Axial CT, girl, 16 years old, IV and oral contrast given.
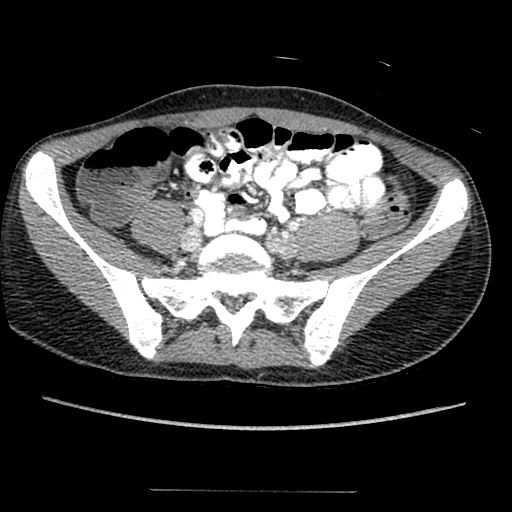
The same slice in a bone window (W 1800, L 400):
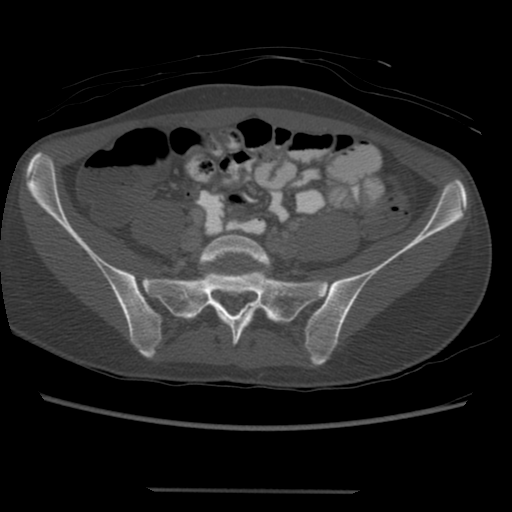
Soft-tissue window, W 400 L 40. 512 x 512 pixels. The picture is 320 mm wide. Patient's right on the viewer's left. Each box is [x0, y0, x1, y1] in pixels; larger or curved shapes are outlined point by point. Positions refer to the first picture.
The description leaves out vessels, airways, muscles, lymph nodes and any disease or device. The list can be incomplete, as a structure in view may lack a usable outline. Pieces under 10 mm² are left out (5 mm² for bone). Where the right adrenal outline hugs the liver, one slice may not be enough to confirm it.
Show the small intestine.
Outline 249,116 285,128 345,133 369,141 381,156 383,195 356,214 327,207 308,215 295,213 292,207 289,218 282,223 267,209 269,199 253,189 248,193 257,200 257,204 252,207 245,205 241,212 247,218 262,218 268,225 265,232 260,235 229,230 204,236 203,212 183,196 189,182 174,152 170,129 173,126 216,128; 69.2 cm².
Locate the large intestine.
Outline 141,125 152,125 167,131 172,152 169,176 151,186 139,208 124,224 114,228 98,225 90,217 91,205 82,203 76,193 80,166 90,153 112,138; outline 390,175 398,179 409,202 409,222 404,229 397,233 375,241 366,240 361,236 358,224 362,217 392,190 392,187 386,181 386,178; 34.0 cm².
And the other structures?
- Bones: outline 38,152 49,156 53,162 61,206 72,228 104,261 132,273 146,302 160,316 161,339 154,347 155,353 152,357 143,355 130,341 122,309 101,270 87,252 35,201 27,189 25,171 30,159; outline 455,179 463,184 467,195 462,218 395,257 364,284 345,317 338,342 321,364 312,363 311,354 304,344 308,320 324,302 324,296 307,304 288,322 273,321 261,308 257,308 237,343 233,344 229,326 218,317 212,306 207,305 193,318 179,317 157,297 150,296 142,285 144,277 191,280 201,278 210,270 235,274 264,269 263,264 243,253 226,253 208,265 199,262 205,249 219,236 234,233 252,239 265,251 270,259 264,272 268,278 288,282 326,280 329,285 342,277 370,270 411,241 427,223 444,186 with a hole 216,290 232,295 254,292 256,297 233,315 212,295
- Skin surface: outline 204,84 293,86 329,94 443,150 461,164 471,177 485,212 491,265 479,304 446,346 431,357 391,375 328,388 279,389 223,381 188,383 123,377 70,361 23,338 13,329 1,297 1,213 22,156 35,143 56,132 98,122 170,92